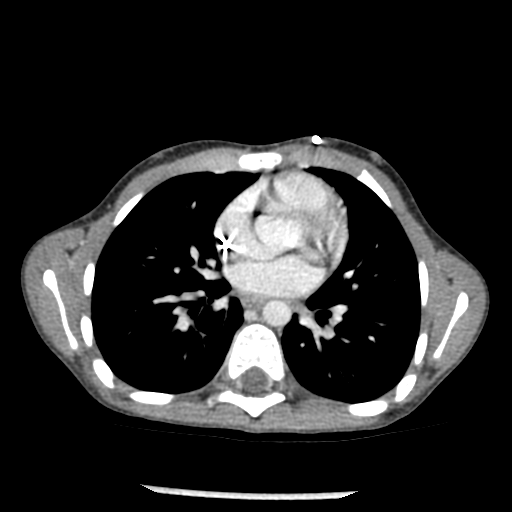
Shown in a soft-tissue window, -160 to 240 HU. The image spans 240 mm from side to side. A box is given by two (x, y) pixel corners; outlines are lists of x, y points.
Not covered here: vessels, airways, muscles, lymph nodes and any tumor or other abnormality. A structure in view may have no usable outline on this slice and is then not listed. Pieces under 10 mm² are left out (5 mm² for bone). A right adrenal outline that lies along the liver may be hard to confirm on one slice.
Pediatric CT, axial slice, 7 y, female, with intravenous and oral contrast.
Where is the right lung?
Outline (196, 172) (246, 172) (256, 177) (226, 204) (216, 218) (212, 232) (216, 255) (208, 257) (202, 264) (197, 248) (194, 245) (189, 248) (191, 267) (195, 271) (206, 280) (223, 279) (229, 285) (227, 292) (212, 301) (211, 309) (214, 312) (226, 309) (230, 301) (236, 299) (243, 319) (220, 366) (206, 383) (177, 393) (141, 389) (115, 374) (96, 342) (92, 324) (96, 265) (114, 230) (149, 192) (170, 178) with a hole (197, 289) (203, 289) (207, 296) (185, 304) (194, 326) (186, 332) (176, 330) (176, 318) (171, 313) (174, 305) (153, 301) (164, 295) (178, 295).
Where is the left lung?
Outline (317, 168) (343, 172) (371, 190) (396, 217) (417, 263) (419, 328) (413, 353) (400, 379) (390, 389) (367, 401) (342, 401) (306, 388) (293, 374) (282, 348) (284, 328) (294, 317) (310, 330) (318, 343) (321, 338) (330, 340) (336, 335) (335, 328) (348, 310) (344, 303) (337, 303) (329, 308) (326, 322) (320, 324) (315, 311) (307, 304) (339, 266) (349, 240) (347, 206) (336, 189) (314, 173).
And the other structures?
- Spinal canal: (239, 367)-(270, 394)
- Heart: outline (282, 171) (303, 172) (322, 180) (340, 198) (346, 214) (346, 237) (337, 263) (311, 293) (298, 299) (234, 287) (220, 265) (214, 245) (215, 228) (226, 208) (261, 178)
- Esophagus: (243, 297)-(263, 310)
- Bones: outline (48, 269) (54, 273) (59, 296) (64, 307) (67, 325) (77, 342) (76, 348) (72, 348) (70, 345) (63, 326) (58, 302) (53, 292) (43, 282) (44, 272); (80, 316)-(92, 345); (83, 263)-(94, 294); (93, 359)-(113, 387); outline (138, 194) (141, 194) (141, 196) (137, 202) (117, 224) (114, 224) (114, 220) (120, 209) (129, 200); (130, 392)-(172, 404); outline (228, 390) (244, 397) (262, 398) (273, 393) (279, 393) (282, 394) (284, 398) (281, 401) (267, 407) (256, 416) (253, 416) (238, 405) (228, 401) (221, 401) (218, 399) (223, 392); (228, 323)-(283, 380); (238, 152)-(281, 169); (349, 400)-(387, 416); outline (363, 170) (365, 170) (384, 191) (390, 202) (389, 205) (369, 186) (358, 178) (358, 176) (361, 174); (395, 374)-(415, 401); (414, 333)-(427, 364); (419, 262)-(428, 305); outline (462, 292) (467, 296) (468, 305) (451, 328) (439, 357) (434, 357) (434, 353) (441, 343) (452, 318) (457, 298)
- Skin surface: outline (305, 136) (344, 140) (379, 155) (400, 176) (430, 225) (479, 272) (487, 288) (487, 314) (467, 354) (414, 410) (389, 425) (366, 431) (290, 435) (185, 427) (131, 417) (97, 401) (46, 345) (32, 322) (21, 282) (22, 265) (31, 247) (49, 232) (90, 210) (130, 169) (161, 150) (198, 140) (261, 144)